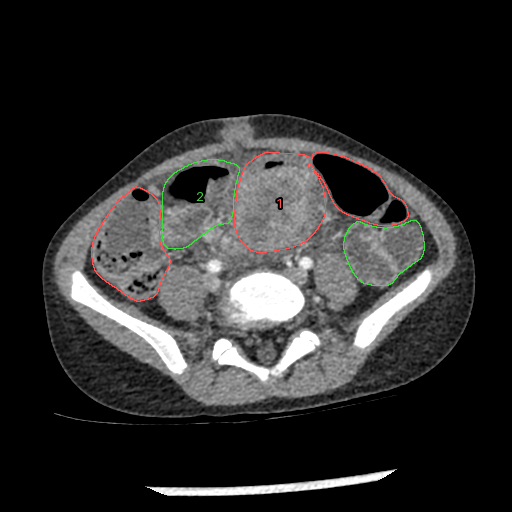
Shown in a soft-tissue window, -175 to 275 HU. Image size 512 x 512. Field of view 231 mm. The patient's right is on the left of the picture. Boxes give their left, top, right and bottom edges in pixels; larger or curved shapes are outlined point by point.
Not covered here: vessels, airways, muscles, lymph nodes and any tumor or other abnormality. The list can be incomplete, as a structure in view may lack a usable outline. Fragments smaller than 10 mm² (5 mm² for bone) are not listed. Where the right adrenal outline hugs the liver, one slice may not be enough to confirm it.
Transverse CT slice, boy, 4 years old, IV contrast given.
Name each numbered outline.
1: large intestine
2: small intestine
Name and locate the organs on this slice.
Small intestine at outline (207, 159) (224, 160) (239, 167) (231, 219) (228, 223) (214, 226) (186, 247) (167, 248) (163, 244) (161, 233) (164, 184) (177, 170); outline (410, 220) (416, 220) (421, 227) (424, 241) (421, 258) (388, 285) (371, 285) (357, 279) (343, 249) (344, 236) (348, 228) (356, 221) (386, 228). Large intestine at outline (135, 186) (151, 193) (159, 203) (159, 240) (170, 259) (157, 293) (140, 301) (128, 297) (102, 279) (94, 270) (91, 257) (92, 242) (98, 228) (115, 203); outline (264, 152) (304, 154) (310, 159) (315, 152) (328, 152) (349, 158) (376, 172) (389, 191) (405, 203) (408, 216) (396, 224) (377, 225) (348, 215) (335, 206) (320, 178) (325, 214) (315, 232) (293, 247) (252, 251) (241, 242) (234, 227) (236, 190) (245, 165). Skeleton: outline (76, 271) (84, 277) (99, 295) (114, 307) (169, 334) (175, 341) (186, 364) (181, 373) (174, 373) (169, 369) (156, 350) (140, 335) (114, 319) (73, 299) (71, 296) (72, 274); outline (305, 330) (315, 334) (319, 343) (312, 350) (293, 361) (279, 374) (275, 375) (270, 372) (265, 380) (262, 380) (253, 372) (242, 367) (231, 364) (220, 364) (212, 356) (215, 343) (220, 339) (226, 339) (236, 349) (238, 354) (247, 362) (255, 366) (271, 370) (280, 362) (294, 338) (298, 337) (300, 333); outline (262, 272) (285, 278) (299, 291) (303, 298) (303, 305) (296, 314) (286, 320) (278, 321) (262, 318) (247, 320) (240, 324) (232, 321) (232, 314) (241, 310) (230, 300) (231, 288) (242, 278); outline (426, 270) (430, 272) (431, 276) (425, 289) (417, 297) (396, 311) (382, 326) (374, 339) (368, 345) (363, 348) (355, 345) (354, 342) (358, 328) (364, 319) (407, 287). The outer skin contour is at outline (254, 114) (295, 116) (327, 126) (411, 173) (450, 207) (467, 236) (474, 270) (473, 302) (461, 335) (442, 360) (412, 381) (380, 393) (321, 407) (268, 414) (150, 418) (102, 405) (74, 383) (52, 345) (43, 291) (44, 259) (52, 238) (83, 202) (161, 137) (194, 122).